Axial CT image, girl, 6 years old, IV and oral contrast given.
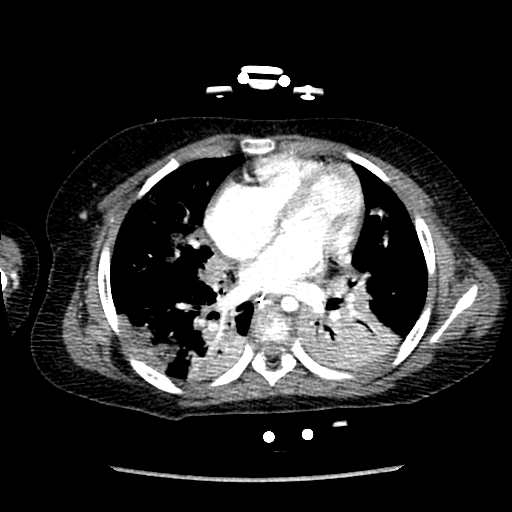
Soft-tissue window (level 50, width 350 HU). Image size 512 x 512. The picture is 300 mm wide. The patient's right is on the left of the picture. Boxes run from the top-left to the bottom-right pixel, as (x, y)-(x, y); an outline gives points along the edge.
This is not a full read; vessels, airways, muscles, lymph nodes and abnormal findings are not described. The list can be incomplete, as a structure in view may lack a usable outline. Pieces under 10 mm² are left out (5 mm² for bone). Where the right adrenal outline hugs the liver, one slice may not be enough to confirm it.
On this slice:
- Right lung: outline (234, 154) (241, 155) (243, 161) (219, 185) (204, 210) (201, 222) (184, 239) (195, 249) (206, 246) (210, 250) (210, 256) (197, 274) (215, 293) (215, 299) (202, 305) (193, 319) (193, 327) (203, 341) (202, 352) (191, 351) (185, 376) (174, 377) (168, 373) (168, 366) (176, 355) (175, 348) (155, 341) (147, 326) (134, 325) (114, 305) (110, 267) (115, 241) (132, 205) (165, 176) (193, 160); (236, 302)-(253, 334); area 52.7 cm²
- Heart: outline (279, 152) (311, 152) (337, 158) (355, 172) (361, 187) (364, 217) (353, 247) (336, 267) (313, 279) (275, 282) (254, 277) (227, 261) (205, 232) (206, 209) (224, 180) (246, 162); area 57.2 cm²
- Esophagus: (253, 291)-(272, 309); area 1.0 cm²
- Vertebral canal: (264, 345)-(281, 362)
- Left lung: outline (356, 165) (374, 174) (397, 195) (409, 214) (423, 253) (427, 269) (425, 302) (405, 335) (385, 325) (372, 311) (371, 296) (367, 290) (368, 275) (352, 264) (365, 213) (362, 187) (354, 169); area 27.6 cm²
- Bone: (1, 270)-(6, 288); outline (104, 251) (107, 253) (109, 257) (109, 289) (116, 315) (117, 330) (115, 330) (110, 325) (104, 313) (98, 289) (98, 269) (100, 259); outline (133, 361) (141, 362) (159, 372) (165, 376) (178, 391) (166, 391) (150, 383) (135, 370) (132, 365); outline (172, 159) (177, 162) (177, 166) (161, 177) (148, 190) (143, 193) (140, 193) (147, 180); outline (247, 344) (251, 348) (253, 359) (259, 354) (263, 356) (265, 369) (269, 372) (275, 372) (280, 370) (283, 366) (282, 357) (287, 354) (295, 360) (295, 363) (290, 370) (277, 379) (272, 385) (254, 368) (251, 360) (248, 362) (236, 378) (226, 383) (215, 385) (214, 382) (238, 361); (243, 138)-(274, 153); (264, 314)-(286, 339); outline (296, 343) (313, 361) (319, 365) (330, 370) (346, 374) (347, 376) (338, 378) (327, 378) (312, 371) (302, 363) (292, 350) (293, 345); outline (348, 154) (360, 156) (369, 161) (378, 167) (386, 176) (387, 179) (382, 179) (365, 166) (348, 157); outline (426, 311) (429, 314) (427, 324) (421, 337) (411, 351) (402, 360) (395, 363) (406, 337) (417, 321); outline (419, 219) (422, 220) (427, 226) (431, 236) (435, 262) (432, 271) (430, 271) (426, 262) (424, 252) (416, 230) (416, 221); outline (474, 286) (477, 288) (472, 302) (452, 319) (435, 341) (431, 341) (431, 338) (434, 334) (449, 318) (458, 301)
- Body surface (skin): outline (6, 222) (21, 227) (34, 242) (38, 254) (38, 277) (30, 297) (28, 317) (13, 334) (5, 303) (5, 293) (0, 286) (0, 243) (3, 238) (3, 225); outline (184, 116) (356, 118) (397, 128) (428, 147) (451, 170) (510, 248) (510, 298) (486, 362) (459, 382) (424, 399) (402, 405) (307, 413) (272, 409) (254, 415) (206, 415) (179, 420) (161, 419) (97, 403) (63, 391) (48, 381) (34, 362) (29, 338) (49, 285) (53, 251) (43, 230) (57, 190) (88, 153) (114, 134) (137, 124)